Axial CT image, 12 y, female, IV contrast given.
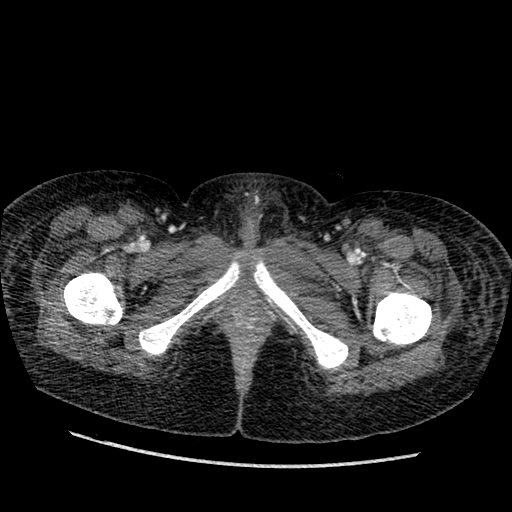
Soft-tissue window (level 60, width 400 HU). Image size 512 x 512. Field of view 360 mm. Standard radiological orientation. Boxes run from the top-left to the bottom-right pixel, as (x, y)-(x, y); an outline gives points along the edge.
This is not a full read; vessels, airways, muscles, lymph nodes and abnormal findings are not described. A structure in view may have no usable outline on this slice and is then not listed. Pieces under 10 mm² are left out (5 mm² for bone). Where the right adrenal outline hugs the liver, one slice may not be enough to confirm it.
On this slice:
The right proximal femur is at outline (88, 273) (99, 273) (110, 282) (115, 298) (121, 308) (121, 315) (116, 323) (86, 323) (76, 319) (68, 311) (63, 296) (65, 285) (73, 278). The left proximal femur is at outline (392, 293) (418, 297) (430, 306) (431, 318) (429, 325) (419, 339) (408, 343) (391, 343) (381, 340) (376, 335) (375, 314) (377, 306) (386, 296). Other bones: outline (233, 263) (237, 265) (238, 273) (237, 278) (232, 285) (182, 323) (170, 338) (163, 351) (158, 354) (153, 354) (142, 347) (139, 337) (140, 332) (161, 324) (179, 314) (202, 292) (222, 278); outline (260, 263) (275, 285) (291, 300) (315, 328) (347, 346) (347, 355) (341, 363) (328, 368) (318, 361) (314, 346) (307, 334) (273, 300) (269, 300) (271, 298) (257, 283) (254, 274) (257, 271) (257, 265). Skin surface: outline (90, 170) (146, 174) (165, 182) (182, 195) (217, 176) (264, 172) (304, 182) (331, 200) (372, 190) (399, 190) (434, 196) (458, 206) (484, 224) (511, 257) (510, 296) (497, 339) (479, 379) (462, 402) (429, 421) (395, 433) (333, 443) (270, 443) (239, 435) (201, 437) (167, 433) (114, 421) (49, 396) (36, 385) (24, 363) (1, 296) (1, 217) (13, 200) (34, 186) (58, 176).